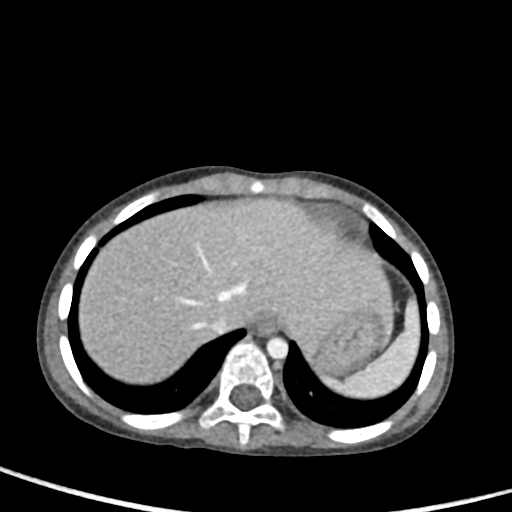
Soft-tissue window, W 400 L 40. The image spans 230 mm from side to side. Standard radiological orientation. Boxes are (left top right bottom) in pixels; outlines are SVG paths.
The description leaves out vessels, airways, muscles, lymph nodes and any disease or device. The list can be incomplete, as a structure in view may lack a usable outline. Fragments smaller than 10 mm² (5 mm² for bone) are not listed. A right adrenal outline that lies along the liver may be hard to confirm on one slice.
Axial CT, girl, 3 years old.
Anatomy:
| Structure | Location |
|---|---|
| Vertebral canal | (231 384 261 409) |
| Right lung | outline M88 263L82 275L74 307L77 339L88 360L103 376L120 386L155 388L166 384L207 344L239 330L243 332L227 348L219 366L205 386L184 405L168 411H135L130 409L129 405L121 407L109 401L84 378L72 350L68 326L75 286Z; outline M179 197H194L195 200L192 203H188L186 205H180L177 207H172L170 209H166L164 211H158L130 225L122 227L126 221L141 210L149 206L159 204L166 200L176 199Z |
| Left lung | outline M423 335L424 356L413 390L398 407L370 423L334 425L319 421L303 412L286 388L284 367L290 347L294 344L309 371L329 393L351 402H376L398 391L406 383L418 361Z; outline M374 227H377L385 235L389 237L408 256L411 261L421 284L423 312L421 309V302L418 298V294L412 282L397 265L391 261H387L377 249L372 235V229Z |
| Heart | outline M325 214L337 215L354 223L359 227L363 233L367 245L363 246L352 243L329 232L318 221V217Z |
| Esophagus | (252 316 278 338) |
| Liver | outline M266 197L296 204L327 233L368 249L377 257L391 290L393 312L391 335L384 349L379 350L385 327L374 311L355 310L343 316L320 340L308 360L274 315L258 314L244 324L205 341L177 369L159 381L131 383L103 370L84 346L78 318L82 286L101 249L132 226L166 212L207 203Z |
| Spleen | outline M412 295L415 296L418 306L420 342L415 361L405 380L392 392L376 398L347 397L326 386L319 377L321 375L333 378L347 377L366 367L386 350L404 326L406 301Z |
| Stomach | outline M355 313H370L379 320L382 327V337L375 352L363 365L345 375L333 376L320 372L314 365V355L318 347L344 319Z |
| Bone | (58 285 71 317); (60 338 84 388); (74 237 94 266); (116 196 152 221); (125 414 178 429); outline M241 344L251 345L265 359L271 376V391L266 397L256 385L241 381L230 390L229 402L243 412L267 404L279 416L277 426L266 422L251 424L245 441H242L240 426L235 421L222 419L207 426L201 422L203 414L217 401L220 395L222 373L230 353Z; (253 184 262 191); outline M385 422L388 424V427L384 431L374 437L361 441L348 443L337 441L333 439L331 436L332 433L339 430L365 428Z; (365 206 394 235); (412 254 427 281); (419 353 435 390); (427 303 439 332) |
| Body surface (skin) | outline M212 165L260 172L315 171L339 176L377 195L418 235L443 281L453 325V364L449 384L436 411L419 430L390 447L358 457L257 460L203 449L134 443L85 422L56 397L40 366L37 321L44 289L68 242L94 213L129 190L172 172Z |